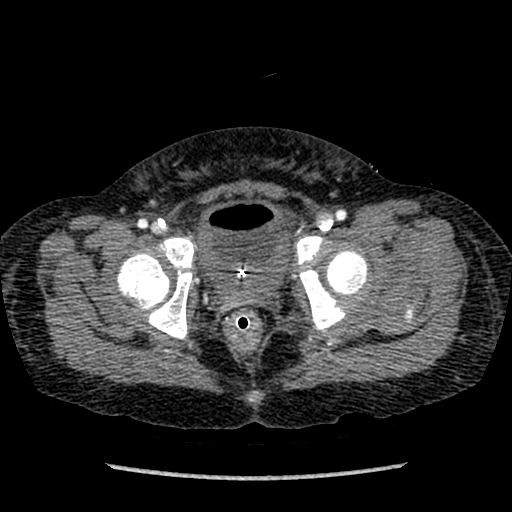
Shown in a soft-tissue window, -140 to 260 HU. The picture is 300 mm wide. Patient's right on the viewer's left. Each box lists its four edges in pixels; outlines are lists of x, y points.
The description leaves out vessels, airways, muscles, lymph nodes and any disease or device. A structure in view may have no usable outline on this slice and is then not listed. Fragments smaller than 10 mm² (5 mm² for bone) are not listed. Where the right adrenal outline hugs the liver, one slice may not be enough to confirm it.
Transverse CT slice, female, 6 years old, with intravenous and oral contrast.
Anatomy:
| Organ or tissue | Where |
|---|---|
| Large intestine | outline (238, 204) (253, 204) (263, 206) (272, 212) (272, 216) (268, 221) (246, 230) (219, 227) (214, 226) (211, 223) (210, 216) (214, 212) |
| Urinary bladder | outline (237, 255) (249, 256) (253, 260) (255, 266) (254, 278) (250, 283) (246, 285) (241, 285) (234, 282) (226, 273) (230, 259) |
| Rectum | outline (242, 307) (249, 307) (255, 310) (259, 314) (262, 325) (262, 339) (260, 345) (256, 349) (248, 352) (239, 352) (231, 349) (227, 345) (222, 332) (222, 321) (225, 316) (231, 311) |
| Uterus and cervix | outline (229, 290) (244, 290) (249, 292) (252, 296) (251, 303) (249, 305) (237, 306) (222, 311) (214, 310) (211, 306) (211, 298) (218, 292) |
| Right femoral head | outline (139, 254) (146, 254) (158, 261) (168, 280) (168, 289) (162, 299) (155, 305) (146, 308) (128, 303) (123, 298) (117, 282) (118, 272) (122, 265) (128, 259) |
| Left femoral head | outline (345, 252) (350, 252) (358, 255) (365, 262) (366, 265) (365, 278) (362, 284) (355, 291) (348, 293) (343, 293) (336, 290) (331, 285) (328, 279) (328, 268) (331, 262) (339, 254) |
| Other bones | outline (179, 270) (182, 273) (189, 272) (191, 274) (191, 282) (185, 301) (186, 333) (181, 338) (175, 337) (158, 329) (149, 321) (150, 315) (173, 296) (177, 286); outline (171, 238) (184, 238) (192, 244) (193, 253) (190, 267) (177, 267) (171, 262) (166, 255) (166, 252) (162, 248) (162, 246) (165, 240); outline (307, 236) (318, 236) (321, 239) (321, 242) (317, 251) (312, 256) (311, 259) (304, 260) (300, 263) (298, 261) (297, 245) (302, 238); outline (307, 270) (312, 270) (317, 274) (317, 278) (323, 289) (334, 299) (335, 304) (344, 313) (342, 318) (323, 329) (319, 329) (316, 326) (312, 316) (310, 301) (300, 278) (300, 274) |
| Skin surface | outline (240, 126) (269, 126) (311, 134) (355, 154) (391, 180) (450, 194) (479, 213) (510, 246) (510, 298) (491, 355) (473, 385) (453, 397) (402, 415) (378, 418) (351, 414) (332, 423) (301, 429) (262, 425) (234, 429) (161, 427) (125, 417) (92, 413) (50, 397) (38, 388) (20, 355) (1, 298) (1, 233) (42, 204) (101, 190) (142, 159) (178, 140) (202, 132) |